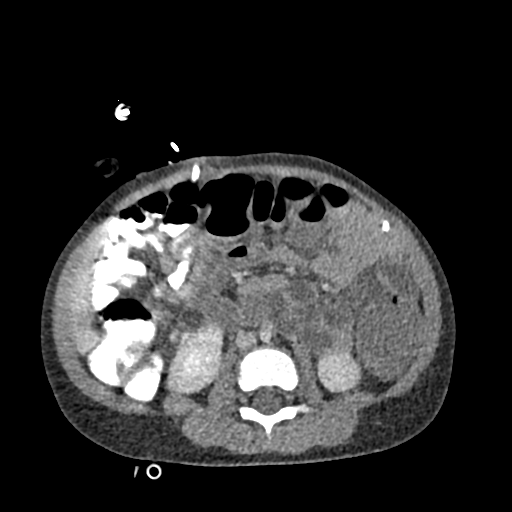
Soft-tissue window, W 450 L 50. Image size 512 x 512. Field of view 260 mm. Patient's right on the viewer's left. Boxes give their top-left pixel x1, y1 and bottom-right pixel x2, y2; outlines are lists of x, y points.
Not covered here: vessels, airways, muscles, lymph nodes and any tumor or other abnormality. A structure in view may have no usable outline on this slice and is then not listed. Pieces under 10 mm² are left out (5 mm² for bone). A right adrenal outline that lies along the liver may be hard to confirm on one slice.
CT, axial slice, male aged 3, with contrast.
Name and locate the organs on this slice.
| Organ or tissue | Where |
|---|---|
| Liver | outline [100, 227, 104, 229, 104, 237, 90, 268, 88, 278, 87, 329, 83, 334, 72, 337, 67, 315, 70, 281, 82, 249] |
| Large intestine | outline [125, 296, 138, 297, 161, 316, 193, 327, 175, 351, 150, 403, 138, 401, 98, 379, 89, 371, 74, 345, 76, 338, 88, 332, 89, 319, 93, 314]; x1=168 y1=179 x2=199 y2=204; outline [387, 292, 416, 302, 426, 319, 425, 336, 417, 356, 404, 374, 392, 383, 384, 383, 374, 378, 358, 359, 355, 348, 355, 324, 360, 311] |
| Small intestine | outline [234, 171, 314, 178, 354, 193, 388, 220, 406, 244, 420, 279, 418, 298, 407, 299, 392, 291, 384, 292, 358, 312, 353, 325, 353, 352, 342, 345, 332, 344, 324, 347, 316, 357, 298, 340, 277, 329, 275, 321, 269, 318, 252, 328, 223, 329, 214, 321, 193, 325, 162, 315, 136, 294, 115, 297, 90, 313, 90, 274, 106, 237, 104, 222, 115, 209, 148, 192, 162, 189, 170, 201, 194, 207, 200, 198, 202, 179] |
| Right kidney | outline [211, 322, 217, 323, 223, 331, 217, 375, 198, 391, 175, 393, 167, 390, 164, 381, 177, 350, 196, 327] |
| Left kidney | x1=317 y1=346 x2=361 y2=392 |
| Bones | x1=238 y1=349 x2=297 y2=391; outline [289, 406, 303, 406, 307, 409, 299, 409, 292, 418, 282, 419, 274, 423, 269, 433, 266, 432, 266, 429, 259, 422, 252, 419, 245, 419, 241, 416, 240, 413, 240, 408, 248, 407, 254, 409, 261, 414, 271, 415, 282, 408] |
| Skin surface | outline [261, 152, 313, 156, 346, 170, 391, 201, 423, 234, 445, 274, 455, 317, 452, 369, 440, 408, 420, 432, 398, 445, 365, 455, 312, 463, 155, 466, 98, 445, 76, 429, 64, 415, 43, 364, 41, 308, 58, 256, 92, 211, 128, 179, 183, 158] |